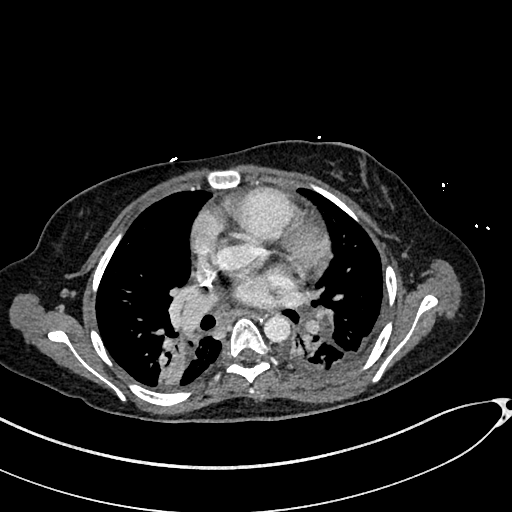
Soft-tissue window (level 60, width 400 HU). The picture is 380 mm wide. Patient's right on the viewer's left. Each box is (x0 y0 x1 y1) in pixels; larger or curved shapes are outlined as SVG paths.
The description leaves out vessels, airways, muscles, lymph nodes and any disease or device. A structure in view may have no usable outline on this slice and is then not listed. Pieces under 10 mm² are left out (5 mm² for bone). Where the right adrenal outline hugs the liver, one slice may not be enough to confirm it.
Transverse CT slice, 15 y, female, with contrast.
Anatomy:
[{"structure": "right lung", "location": ["outline M197 190L209 193L210 197L197 212L189 231V276L181 286H174L168 292L171 301L167 312L172 331L167 333L160 327L154 332L161 337V351L156 360L159 373L156 382L148 385L124 369L106 347L96 317L98 287L116 248L142 212L167 196Z", "outline M208 337L218 341L221 345L217 356L191 381L183 383L181 380L184 372L191 362L197 359L198 357L196 355V351L198 348L201 347V341Z", "(201 315 215 329)"], "area": "71.7 cm²"},
{"structure": "heart", "location": ["outline M252 184L280 186L297 192L317 209L327 231L329 262L307 295L292 307L259 308L225 303L201 290L191 274L190 233L200 210L216 194Z"], "area": "79.2 cm²"},
{"structure": "spinal canal", "location": ["(238 349 257 366)"]},
{"structure": "esophagus", "location": ["(246 310 267 324)"], "area": "1.3 cm²"},
{"structure": "left lung", "location": ["outline M304 191L322 196L356 222L379 255V311L369 332L352 349L337 343L334 337L336 313L319 302L326 287L318 286V283L330 266L334 251L323 212Z with a hole M336 293H343L344 297L334 302L331 298Z"], "area": "34.4 cm²"},
{"structure": "left breast", "location": ["outline M338 149H354L369 158L397 206L399 212L396 218L386 221L374 216L325 170L320 158L328 152Z"], "area": "16.1 cm²"},
{"structure": "bones", "location": ["outline M57 330H61L67 336L73 349L81 359L103 378L115 386L122 393L125 399L122 400L112 387L86 368L66 343L53 341L48 337L49 332Z", "outline M93 331L99 336L105 353L111 362L110 365L106 363L95 350L91 340V333Z", "outline M118 236L120 237L119 240L103 270L97 287L94 289L92 285L94 274L98 264L106 250Z", "outline M131 385H137L144 389L157 393H188L189 395L184 400L176 404L162 406L151 403L137 396L131 390Z", "(209 171 239 188)", "outline M262 362L268 363L269 367L259 373L250 382L244 376L238 373L227 371V369L232 364H237L243 368H252Z", "(230 319 266 356)", "outline M313 186L321 188L335 196L353 212L356 219L333 201L317 191Z", "outline M389 323L391 324V331L382 352L379 357L369 367L364 368L379 335L386 325Z", "outline M427 295H432L436 298L437 303L420 314L405 343L388 362L379 379L374 381L373 378L381 365L405 338L412 328L420 304Z", "(386 267 396 304)"]},
{"structure": "skin surface", "location": ["outline M287 140L339 142L363 150L397 175L425 210L467 247L483 279V307L471 333L446 358L400 387L366 401L305 417L236 423H158L113 415L1 366L0 270L32 251L49 219L65 202L99 182L145 166L171 160L208 158Z"]}]